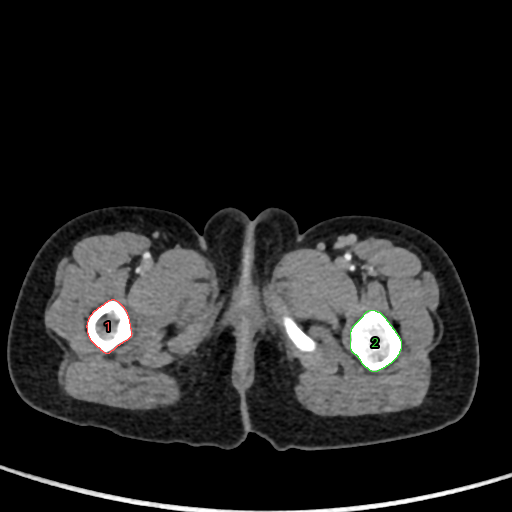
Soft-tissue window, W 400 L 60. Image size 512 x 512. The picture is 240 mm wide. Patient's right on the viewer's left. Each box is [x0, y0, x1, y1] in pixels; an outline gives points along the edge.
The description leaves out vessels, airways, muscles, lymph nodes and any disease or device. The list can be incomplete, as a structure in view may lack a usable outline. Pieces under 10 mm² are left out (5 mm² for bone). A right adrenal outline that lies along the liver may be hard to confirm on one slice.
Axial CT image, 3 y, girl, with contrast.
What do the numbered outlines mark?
1: right proximal femur
2: left proximal femur
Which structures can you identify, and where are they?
Right proximal femur at [86, 299, 132, 353]; 3.9 cm². Left proximal femur: [350, 310, 401, 371]; 5.1 cm². Other bones: outline 286,319 291,320 312,341 312,349 308,351 303,350 294,343 286,330. Skin surface at outline 112,206 165,210 184,218 200,233 207,220 222,210 239,210 252,219 265,210 281,210 295,219 301,232 338,216 375,216 401,222 423,232 445,251 453,263 475,322 479,373 467,410 450,425 426,435 367,449 329,453 280,449 253,433 244,442 225,449 169,442 144,443 100,429 66,423 37,411 16,391 6,363 6,336 20,288 34,257 61,226 87,212.